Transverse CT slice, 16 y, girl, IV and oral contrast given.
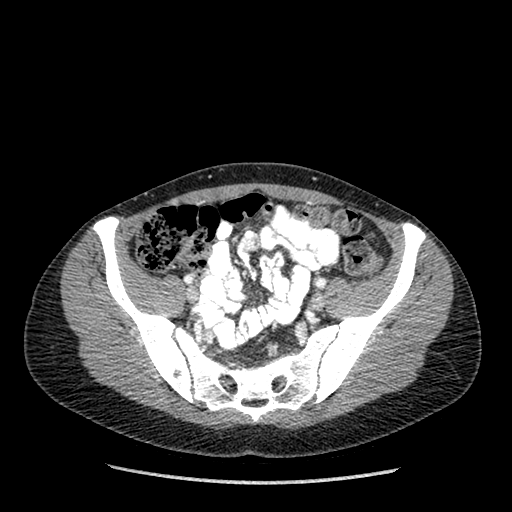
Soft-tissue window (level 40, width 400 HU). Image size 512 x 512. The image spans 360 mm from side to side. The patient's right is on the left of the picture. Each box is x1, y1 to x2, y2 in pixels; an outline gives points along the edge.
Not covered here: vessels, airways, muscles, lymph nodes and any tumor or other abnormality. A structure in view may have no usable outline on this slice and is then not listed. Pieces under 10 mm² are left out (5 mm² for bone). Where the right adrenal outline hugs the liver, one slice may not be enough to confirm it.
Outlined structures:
The small intestine is at outline [248, 192, 260, 193, 278, 202, 296, 220, 334, 232, 339, 241, 339, 257, 333, 264, 311, 274, 301, 307, 291, 322, 274, 321, 243, 343, 226, 349, 215, 333, 192, 314, 192, 309, 198, 300, 200, 282, 209, 269, 221, 223, 220, 205]. Large intestine: outline [186, 202, 212, 202, 219, 211, 219, 222, 209, 259, 197, 271, 152, 275, 136, 260, 136, 230, 153, 209]; outline [296, 204, 328, 205, 359, 214, 365, 226, 377, 237, 384, 257, 382, 270, 367, 277, 355, 277, 346, 274, 342, 266, 343, 237, 334, 229, 314, 225, 295, 217, 291, 210]. The bones are at outline [108, 217, 118, 221, 114, 233, 115, 253, 130, 300, 141, 312, 165, 314, 176, 328, 181, 328, 193, 338, 198, 349, 223, 368, 217, 379, 228, 392, 238, 390, 230, 371, 254, 370, 296, 355, 318, 330, 337, 325, 347, 316, 373, 313, 389, 295, 398, 274, 405, 245, 403, 226, 412, 224, 425, 236, 417, 250, 408, 290, 370, 334, 340, 385, 317, 403, 314, 394, 295, 410, 276, 408, 255, 421, 249, 414, 235, 408, 211, 410, 204, 401, 193, 396, 193, 401, 188, 401, 157, 371, 134, 321, 116, 302, 106, 282, 105, 255, 94, 225] with a hole [278, 375, 286, 377, 282, 383, 284, 389, 279, 393, 271, 389, 271, 381] with a hole [251, 397, 266, 397, 269, 401, 256, 408, 240, 403, 243, 398]. Skin surface at outline [234, 162, 280, 162, 330, 174, 411, 214, 444, 244, 469, 284, 481, 332, 477, 373, 469, 388, 455, 402, 400, 431, 341, 451, 279, 459, 230, 458, 180, 453, 130, 439, 66, 409, 40, 388, 26, 365, 24, 326, 38, 281, 67, 241, 87, 221, 116, 204, 189, 172].